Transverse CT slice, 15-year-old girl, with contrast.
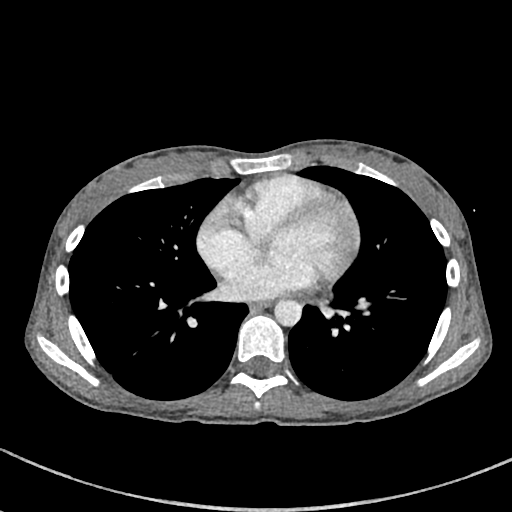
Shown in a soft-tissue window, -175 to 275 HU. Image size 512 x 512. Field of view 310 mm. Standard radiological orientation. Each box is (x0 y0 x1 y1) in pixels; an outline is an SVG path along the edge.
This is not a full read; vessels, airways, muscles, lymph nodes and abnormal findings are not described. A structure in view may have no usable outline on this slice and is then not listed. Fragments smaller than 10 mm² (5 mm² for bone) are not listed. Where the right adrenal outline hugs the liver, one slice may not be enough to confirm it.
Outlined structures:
Right breast: outline M168 153H189L195 158L197 165L193 169L157 174L136 181L94 208L63 236L58 233L60 220L66 209L95 178L120 164L147 156Z. Right lung at outline M203 178H227L236 183L205 214L195 234V251L215 285L178 307L175 310L177 318L184 315L185 308L197 302L243 304L247 312L237 328L235 346L225 370L208 387L178 399H151L121 385L96 356L70 300L68 267L88 225L119 198L145 190L181 186Z with a hole M160 297L168 304L164 310L156 309Z with a hole M188 315L198 321L196 328H189L185 323Z. Heart: outline M272 172H286L332 188L343 196L353 213L359 236L357 251L325 297L231 299L197 248L203 222L223 199L247 178Z. The spinal canal is at outline M254 357H263L272 362L273 369L272 373L269 376L258 377L248 373L246 369V364Z. Esophagus: (250 301 263 315). Left lung at outline M313 166L339 168L400 190L423 213L445 257V301L425 352L400 381L365 399H338L315 391L296 374L290 361L288 336L306 306H314L327 320L337 316L345 320L352 314L350 309L332 306L334 288L346 277L357 259L362 241L360 223L346 195L332 185L300 174Z with a hole M391 289L396 290L394 295L406 299H388L385 296Z with a hole M361 295L372 302L369 316L353 309Z with a hole M344 321L350 325L348 332L341 327Z with a hole M334 326L340 329L335 338L329 329Z. Left breast at outline M370 151L383 154L417 169L433 187L449 197L461 216L465 232L464 239L458 240L445 224L434 216L404 186L391 176L370 165L361 157L362 154Z. Skeleton: outline M38 336H41L54 344L72 361L80 365L98 381L97 385H93L76 371L56 362L51 358L41 347L38 341Z; outline M61 265L67 271L68 289L66 292L60 295L57 292L55 285V273L58 267Z; outline M78 226L83 227V233L77 244L71 250L67 251L65 247L66 240Z; outline M70 316H73L79 323L93 351L94 356L92 359V364L89 363L80 353L72 339L68 326V319Z; (130 176 163 191); outline M279 155H288L290 163L285 167L275 170H267L260 172L257 171L253 173H240L236 170L231 162L232 160L236 159L268 158Z; outline M241 372L251 378L258 380L267 379L276 375H281L287 380V382L281 385L271 387L258 397L246 385L239 382H231L232 379Z; outline M256 316H264L271 319L281 330L283 336V357L280 361H274L262 354H256L245 361H241L238 358L240 331L247 321Z; (255 402 259 407); (287 372 297 384); outline M360 163L386 176L395 184L388 183L361 172H356L360 166Z; outline M476 339L479 340L478 346L460 364L446 370L423 385H420L418 383V381L421 378L425 377L435 370L461 347Z; outline M447 308H449L450 310V323L446 334L433 356L425 363L429 355L428 349L432 336L434 334L441 314Z; outline M433 219L439 222L447 232L450 239L448 245L442 244L434 233L431 226V221Z; outline M452 259H454L457 262L460 274L459 281L455 286L450 285L446 277L447 266L450 260Z. Outer skin contour: outline M316 139L362 142L396 152L427 172L461 211L471 237L491 331L489 355L465 384L408 411L374 421L342 425H216L161 421L96 409L62 391L40 371L26 348L25 329L52 230L67 204L85 185L128 158L162 148L198 144L243 152H264Z.